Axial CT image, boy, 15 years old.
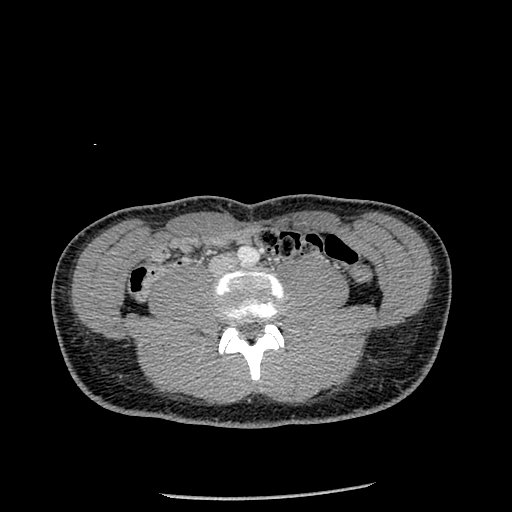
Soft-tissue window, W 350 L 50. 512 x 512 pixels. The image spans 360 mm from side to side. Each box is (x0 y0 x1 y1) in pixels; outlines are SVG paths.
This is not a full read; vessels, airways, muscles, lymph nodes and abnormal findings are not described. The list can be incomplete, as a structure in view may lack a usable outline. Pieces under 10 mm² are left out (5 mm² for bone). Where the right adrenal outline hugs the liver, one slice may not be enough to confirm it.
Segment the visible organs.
| Organ or tissue | Where |
|---|---|
| Small intestine | outline M248 227L253 229L252 242L248 244L228 243L217 247L202 245L186 252H176L160 262L153 261L148 257L154 248L175 238L203 233L230 232Z; outline M185 257L188 259V263L185 266L177 267L168 271H166L163 268L165 264Z |
| Large intestine | outline M143 263L154 264L159 266L161 268V275L151 285L146 300L143 303H137L127 292L126 286L130 271L135 266Z; outline M264 228L316 230L335 234L351 245L359 253L360 259L371 267V277L363 283H358L337 262L314 249L304 251L287 260L271 261L267 258L263 248L254 241L255 233Z |
| Bones | (218 274 235 291); outline M269 324L277 328L283 338V344L276 349H267L264 351L259 366V377L257 379H253L244 356L239 352H220L218 349L220 340L228 328H233L237 332L240 339L248 345H253L264 334V329Z; (252 304 274 316); (272 279 280 293) |
| Skin surface | outline M291 194H319L392 204L422 218L441 239L451 268L449 312L435 360L410 394L385 409L350 419L242 429L118 413L99 405L80 389L60 350L52 317L51 292L58 260L81 230L112 212L133 206L192 196H220L253 203Z |